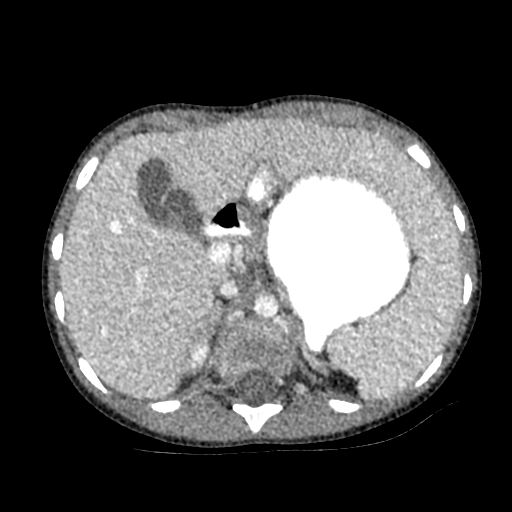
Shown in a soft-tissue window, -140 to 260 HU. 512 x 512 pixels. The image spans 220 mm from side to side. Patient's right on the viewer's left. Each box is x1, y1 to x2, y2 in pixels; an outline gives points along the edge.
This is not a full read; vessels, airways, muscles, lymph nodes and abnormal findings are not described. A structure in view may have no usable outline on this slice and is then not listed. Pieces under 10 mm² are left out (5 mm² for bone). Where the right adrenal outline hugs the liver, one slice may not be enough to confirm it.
CT, axial slice, 7 y, boy, with intravenous contrast.
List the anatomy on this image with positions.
Liver at outline [266, 118, 300, 118, 358, 128, 391, 141, 425, 172, 435, 186, 457, 234, 460, 261, 456, 263, 416, 255, 394, 206, 375, 187, 360, 179, 315, 172, 282, 188, 274, 167, 265, 158, 251, 170, 239, 196, 203, 209, 196, 206, 186, 189, 174, 186, 172, 172, 165, 160, 149, 156, 138, 165, 133, 184, 136, 200, 148, 223, 201, 242, 211, 262, 217, 267, 226, 266, 228, 274, 215, 294, 207, 320, 206, 337, 192, 350, 187, 372, 178, 388, 160, 399, 139, 399, 113, 390, 78, 349, 67, 322, 61, 262, 70, 219, 82, 192, 107, 153, 126, 138]; x1=245 y1=235 x2=260 y2=263. The gallbladder is at x1=136 y1=158 x2=170 y2=225. Large intestine at x1=163 y1=190 x2=200 y2=237. The right kidney is at x1=191 y1=342 x2=209 y2=371. Duodenum: x1=202 y1=202 x2=253 y2=239. The right adrenal gland is at x1=209 y1=299 x2=221 y2=336. Spinal canal: x1=241 y1=373 x2=272 y2=403. The stomach is at x1=244 y1=161 x2=277 y2=205; outline [318, 174, 361, 182, 388, 203, 407, 238, 409, 269, 400, 291, 387, 305, 371, 315, 335, 328, 327, 336, 322, 349, 312, 353, 302, 321, 280, 279, 267, 262, 265, 241, 269, 217, 279, 198, 302, 179]. Left adrenal gland at x1=301 y1=345 x2=328 y2=376. Spleen at outline [422, 259, 450, 262, 459, 270, 461, 298, 452, 329, 423, 370, 406, 386, 383, 399, 364, 399, 358, 395, 357, 382, 343, 373, 329, 356, 328, 339, 334, 331, 373, 317, 391, 305, 408, 285, 414, 263]. The bones are at x1=51 y1=233 x2=63 y2=259; x1=54 y1=292 x2=64 y2=321; x1=76 y1=157 x2=98 y2=189; x1=78 y1=358 x2=106 y2=392; x1=151 y1=400 x2=179 y2=412; outline [266, 403, 279, 404, 281, 406, 281, 409, 277, 413, 270, 416, 256, 432, 254, 432, 250, 428, 245, 418, 233, 409, 234, 404, 245, 404, 253, 408, 259, 407]; x1=329 y1=399 x2=359 y2=412; x1=407 y1=144 x2=430 y2=168; outline [439, 355, 441, 355, 441, 361, 437, 369, 423, 383, 416, 386, 415, 383, 433, 361, 433, 359]; x1=453 y1=205 x2=465 y2=231; x1=463 y1=274 x2=472 y2=303. Skin surface: outline [296, 94, 354, 100, 393, 116, 431, 147, 451, 176, 470, 213, 481, 264, 479, 306, 458, 360, 438, 389, 412, 411, 369, 431, 331, 442, 186, 447, 152, 439, 117, 423, 93, 406, 69, 378, 54, 347, 43, 307, 44, 243, 52, 214, 74, 164, 102, 129, 125, 114, 146, 106, 162, 103, 231, 106].